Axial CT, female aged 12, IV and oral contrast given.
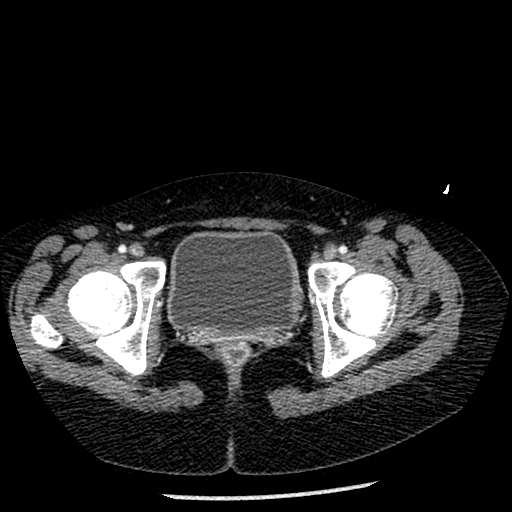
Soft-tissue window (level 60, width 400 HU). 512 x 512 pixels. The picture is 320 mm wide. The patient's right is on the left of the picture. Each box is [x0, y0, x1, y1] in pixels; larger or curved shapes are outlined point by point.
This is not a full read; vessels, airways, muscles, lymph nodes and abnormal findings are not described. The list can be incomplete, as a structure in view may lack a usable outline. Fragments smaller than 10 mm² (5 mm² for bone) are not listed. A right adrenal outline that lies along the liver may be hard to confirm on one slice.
Outlined structures:
| Organ or tissue | Where |
|---|---|
| Head of the right femur | [30, 314, 63, 348]; outline 95,270 104,270 119,277 128,287 131,297 131,312 128,319 120,328 107,334 93,333 82,327 71,315 67,304 68,293 75,282 84,274; area 15.7 cm² |
| Bladder | outline 264,230 279,234 293,255 299,284 297,325 284,332 261,334 192,333 174,328 167,315 167,298 177,244 197,231; area 49.2 cm² |
| Uterus with cervix | [207, 334, 261, 343]; area 1.4 cm² |
| Rectum | [218, 341, 251, 366]; area 2.5 cm² |
| Head of the left femur | outline 365,273 374,273 387,278 395,284 398,290 391,324 386,333 378,337 356,333 341,318 340,291 352,278; area 11.8 cm² |
| Remaining bones | outline 138,261 161,261 165,266 165,274 163,285 153,298 146,339 146,367 141,373 133,374 95,343 100,335 117,331 129,319 132,312 132,297 129,287 122,279 120,269 128,263; outline 324,262 346,263 355,270 353,276 339,291 340,318 350,330 369,337 376,344 372,349 330,376 324,376 321,372 324,360 322,321 316,293 309,275 315,263 |
| Body surface (skin) | outline 218,172 265,172 299,178 394,210 439,220 466,236 491,262 507,289 508,299 489,359 462,405 445,420 398,445 342,465 289,475 148,473 109,463 87,447 54,412 20,355 1,297 1,235 38,218 89,210 175,180 |